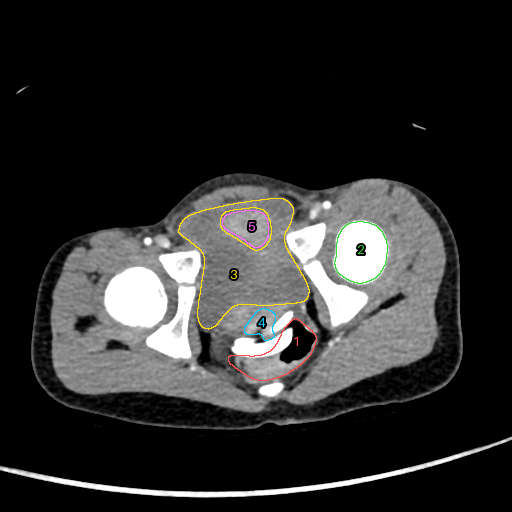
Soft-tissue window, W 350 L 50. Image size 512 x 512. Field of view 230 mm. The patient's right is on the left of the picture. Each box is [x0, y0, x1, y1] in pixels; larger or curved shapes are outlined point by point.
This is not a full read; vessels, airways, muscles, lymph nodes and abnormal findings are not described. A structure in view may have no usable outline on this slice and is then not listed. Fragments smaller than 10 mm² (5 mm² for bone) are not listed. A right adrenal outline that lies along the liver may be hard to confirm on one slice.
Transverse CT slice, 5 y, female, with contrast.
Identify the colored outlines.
1: rectum
2: head of the left femur
3: bladder
4: large bowel
5: small bowel
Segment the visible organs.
Head of the right femur: outline 136,267 146,268 153,272 165,291 165,310 160,319 151,325 137,326 123,323 113,317 106,310 104,304 104,295 109,283 122,272
Bladder: outline 268,198 283,198 293,207 284,241 307,283 307,298 285,304 238,304 215,326 202,327 197,308 204,257 178,232 180,223 188,215 201,210 with a hole 250,207 262,209 271,227 269,240 257,250 227,233 220,225 221,216 226,211
Uterus with cervix: [220, 306, 254, 328]
Small bowel: [222, 210, 268, 247]
Rectum: outline 294,318 300,320 316,336 310,355 296,368 276,378 257,380 247,376 229,363 228,356 230,355 253,356 269,351 277,342 284,327
Large bowel: [244, 308, 275, 340]
Head of the left femur: outline 356,221 369,222 376,225 382,231 387,243 386,261 382,270 375,278 362,283 350,281 340,275 334,264 338,234 346,224
Remaining bones: outline 180,286 193,286 195,291 187,322 187,339 190,355 188,357 176,358 150,347 146,343 146,340 161,326 169,323 176,315 178,310 178,289; [159, 250, 200, 283]; [260, 383, 282, 395]; outline 320,223 325,225 324,237 317,252 308,258 305,263 308,264 314,260 318,261 325,274 335,284 345,285 363,292 367,296 364,305 350,319 337,325 332,324 329,309 323,296 303,268 305,265 290,249 286,239 286,236 293,231
Body surface (skin): outline 232,173 260,174 313,188 364,178 384,178 408,184 431,199 451,228 459,257 462,349 458,367 450,380 428,395 402,403 356,411 324,421 244,430 178,429 128,423 79,411 47,393 32,365 31,334 38,287 54,253 68,241 89,232 156,220 198,185